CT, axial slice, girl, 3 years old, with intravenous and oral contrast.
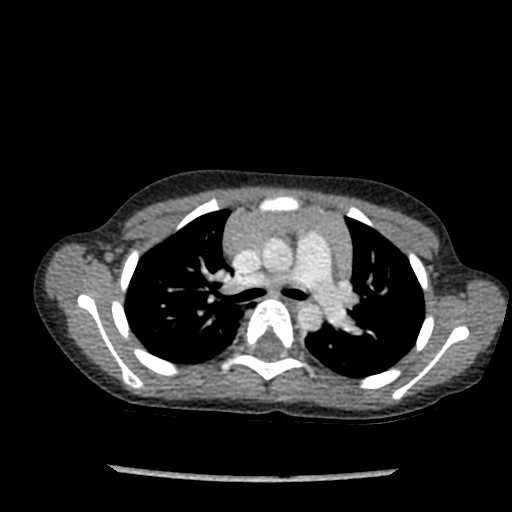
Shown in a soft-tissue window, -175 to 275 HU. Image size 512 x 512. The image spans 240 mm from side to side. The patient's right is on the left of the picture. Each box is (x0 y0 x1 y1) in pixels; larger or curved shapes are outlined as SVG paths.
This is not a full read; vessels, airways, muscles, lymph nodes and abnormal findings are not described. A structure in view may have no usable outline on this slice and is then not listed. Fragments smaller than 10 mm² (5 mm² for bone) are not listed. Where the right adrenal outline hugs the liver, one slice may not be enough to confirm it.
Outlined structures:
Right lung: outline M220 210L228 212L221 235L225 267L212 272L202 262L199 267L201 274L216 286L215 290L222 296L253 288L263 293L239 303L235 335L219 353L194 363L173 362L150 352L133 332L125 311L128 287L138 262L147 252L193 220Z
Thymus: outline M310 205L322 206L343 218L352 247L348 275L341 277L339 274L338 256L331 240L314 229L300 231L292 241L284 235H271L259 248L246 246L238 249L231 257L225 254L224 227L235 210L250 206L261 212H287Z
Vertebral canal: (252 332 284 361)
Esophagus: (286 299 303 312)
Left lung: outline M349 218L375 230L405 256L421 288L424 305L423 320L411 348L384 370L365 376L339 373L318 359L306 345V338L324 326L351 336L374 334L370 329L361 327L350 314L362 297L354 289L352 281L353 244L346 223Z
Bone: outline M83 294L89 296L94 301L101 326L107 338L118 357L141 382V385L139 387H134L124 380L121 367L106 345L93 316L86 309L78 304L77 299L79 296Z; (112 302 127 336); (120 252 137 288); outline M137 350H142L148 354L168 362L173 368L174 372L170 375H165L150 369L139 360L135 353Z; outline M213 199L216 201L218 207L217 209L202 213L182 226L178 227L181 221L188 214L191 213L197 207Z; outline M237 356H251L267 363L278 362L290 358L298 361L301 365L298 367L286 369L266 379L254 369L241 363L233 362L226 369L223 368L224 364Z; (247 299 292 347); (261 197 297 210); (348 207 371 224); (362 370 398 388); outline M462 326H464L468 330L467 337L449 345L438 358L437 361L419 379L415 381L400 397H393V394L397 390L405 386L418 376L429 365L430 362L442 349L454 328Z; (410 254 427 287); (417 318 433 349)
Body surface (skin): outline M201 169L364 178L395 187L423 203L441 221L462 260L496 279L508 295L497 338L478 378L462 391L425 408L379 419H322L279 413L242 414L147 407L123 401L92 382L63 353L39 315L34 298V280L42 259L63 238L104 222L144 187L174 174Z